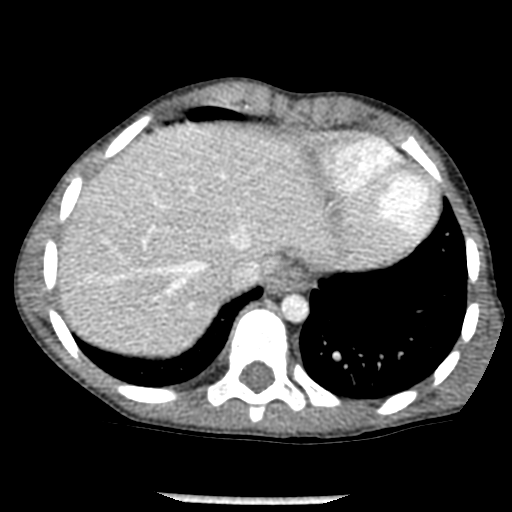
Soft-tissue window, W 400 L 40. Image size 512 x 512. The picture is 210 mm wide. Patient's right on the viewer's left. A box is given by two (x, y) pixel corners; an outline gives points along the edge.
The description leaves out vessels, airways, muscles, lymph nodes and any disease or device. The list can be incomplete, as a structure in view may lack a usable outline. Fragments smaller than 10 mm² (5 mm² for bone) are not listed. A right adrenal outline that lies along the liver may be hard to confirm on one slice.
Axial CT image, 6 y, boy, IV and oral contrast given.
Structures:
| Label | Position |
|---|---|
| Spinal canal | (242, 362)-(272, 391) |
| Right lung | outline (257, 288) (260, 290) (259, 295) (248, 299) (238, 309) (221, 350) (202, 371) (189, 379) (161, 386) (130, 383) (105, 371) (91, 356) (93, 350) (146, 360) (177, 356) (197, 342) (222, 307); (190, 108)-(235, 120); 7.9 cm² |
| Left lung | outline (445, 211) (450, 211) (455, 219) (465, 253) (463, 318) (445, 356) (429, 373) (405, 386) (393, 386) (383, 378) (362, 384) (351, 372) (341, 384) (316, 380) (306, 369) (300, 344) (302, 330) (312, 310) (312, 294) (317, 291) (344, 297) (349, 292) (372, 291) (408, 263) (432, 235) with a hole (333, 349) (339, 349) (349, 362) (346, 372) (331, 360); 28.0 cm² |
| Heart | outline (325, 130) (353, 130) (383, 138) (406, 152) (436, 184) (441, 195) (439, 216) (422, 241) (404, 256) (385, 265) (360, 267) (341, 253) (310, 158) (312, 137); 21.9 cm² |
| Esophagus | (279, 267)-(302, 289) |
| Liver | outline (199, 122) (257, 124) (291, 136) (299, 144) (310, 168) (337, 253) (348, 266) (318, 270) (291, 255) (283, 255) (267, 278) (227, 298) (202, 333) (184, 349) (170, 355) (133, 356) (85, 341) (68, 322) (58, 294) (62, 240) (80, 197) (102, 169) (146, 134) (165, 126); 77.1 cm² |
| Bones | (43, 241)-(57, 288); (50, 310)-(77, 358); (60, 177)-(81, 220); outline (146, 116) (149, 117) (147, 123) (130, 141) (119, 151) (111, 156) (106, 157) (106, 151) (111, 143) (125, 129); (118, 386)-(175, 403); outline (256, 309) (271, 312) (284, 327) (285, 374) (305, 402) (298, 410) (294, 410) (280, 398) (271, 399) (264, 404) (254, 404) (234, 396) (218, 405) (212, 404) (208, 399) (208, 389) (219, 382) (230, 369) (232, 340) (239, 321) (245, 314) with a hole (254, 359) (263, 360) (275, 376) (275, 381) (259, 394) (255, 394) (238, 380) (241, 369); (250, 406)-(264, 421); outline (297, 365) (312, 381) (334, 396) (338, 403) (333, 406) (314, 405) (311, 402) (306, 390) (296, 380) (294, 376) (294, 369); (378, 391)-(415, 414); outline (410, 136) (415, 140) (419, 147) (434, 164) (440, 177) (439, 181) (431, 175) (416, 159) (401, 146); (434, 351)-(459, 384); (462, 304)-(478, 341); (466, 238)-(479, 280) |
| Skin surface | outline (223, 77) (250, 78) (297, 91) (351, 92) (380, 100) (419, 123) (452, 159) (469, 190) (485, 231) (502, 313) (489, 359) (470, 394) (454, 411) (434, 419) (340, 441) (268, 441) (173, 433) (134, 421) (111, 408) (61, 369) (32, 337) (16, 304) (14, 272) (24, 238) (57, 182) (88, 147) (152, 100) (184, 86) |